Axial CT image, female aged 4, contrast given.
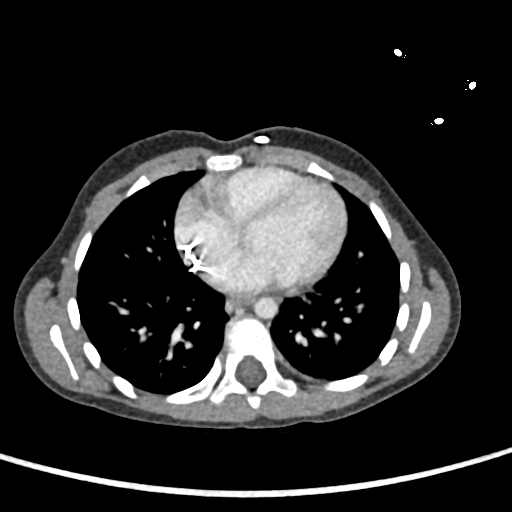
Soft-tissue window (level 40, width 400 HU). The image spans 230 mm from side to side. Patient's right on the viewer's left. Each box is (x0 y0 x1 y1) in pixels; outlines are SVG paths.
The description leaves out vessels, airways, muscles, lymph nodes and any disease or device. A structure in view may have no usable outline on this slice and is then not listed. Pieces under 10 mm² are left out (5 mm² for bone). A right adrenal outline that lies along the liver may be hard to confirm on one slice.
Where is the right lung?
Outline M188 172L199 175L175 202L170 235L185 271L222 298L226 318L221 323L219 347L209 368L201 376L192 365L175 362L180 348L186 353L194 351L201 339L202 320L194 316L196 309L188 304L183 307L182 314L192 319L175 322L167 340L155 349L157 355L147 366L141 368L134 355L160 331L157 321L140 325L128 323L122 327L120 329L129 333L131 338L111 356L110 362H106L80 314L78 288L84 255L106 221L128 199L160 180Z with a hole M164 197L168 200L164 211L168 220L165 232L153 222L159 216V203Z with a hole M145 243L164 257L160 265L144 250Z with a hole M122 295L138 303L136 317L121 318L103 302Z with a hole M140 295L158 309L157 314L145 306Z.
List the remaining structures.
- Heart: outline M260 166L288 168L327 183L337 192L345 210L346 228L333 259L318 279L299 291L239 294L220 289L192 271L176 247V211L182 196L192 185L211 174Z
- Esophagus: (230 298 243 307)
- Spinal canal: (235 356 266 387)
- Left lung: outline M346 196L362 204L377 223L397 262L398 279L397 311L383 345L375 356L356 357L352 362L342 353L344 336L333 327L334 319L327 312L316 309V301L324 296L320 286L337 267L350 233Z with a hole M359 245L365 252L364 258L358 266L346 268L344 264L353 262Z with a hole M343 290V303L348 309L362 298L368 305L349 326L337 319L330 303Z
- Bones: outline M54 325H56L59 328L65 350L77 374L76 379L72 376L70 368L65 358L51 340L50 330Z; (67 298 79 329); (75 233 91 269); (84 343 99 367); (113 377 135 397); (128 176 149 195); outline M216 359H218L220 363V372L213 383L209 393L205 397L188 403H173L167 400L168 397L173 394L190 388L199 383L210 372L214 366Z; (208 155 240 170); outline M244 319L256 320L266 330L271 343L275 369L283 380H289L295 385V392L292 395L287 396L275 390H270L264 394L258 393L257 390L266 379L267 372L260 360L252 354H245L237 363L234 372L235 379L245 388V392L227 393L217 403L210 398L218 389L226 373V360L232 352L228 335L233 325Z; (248 396 259 407); (308 162 332 179); (327 375 367 391); (370 203 390 237); (380 339 397 364); (397 304 408 330); (400 262 410 291); (409 302 430 352)
- Skin surface: outline M278 126L323 134L365 157L441 250L455 276L460 298L457 332L442 360L414 384L355 414L332 421L271 429L197 431L155 425L81 405L49 388L34 373L20 349L14 328V304L24 276L60 229L92 173L125 146L162 132L192 130L232 138Z